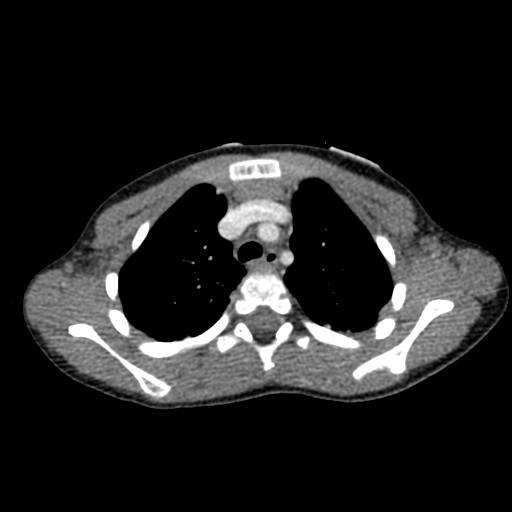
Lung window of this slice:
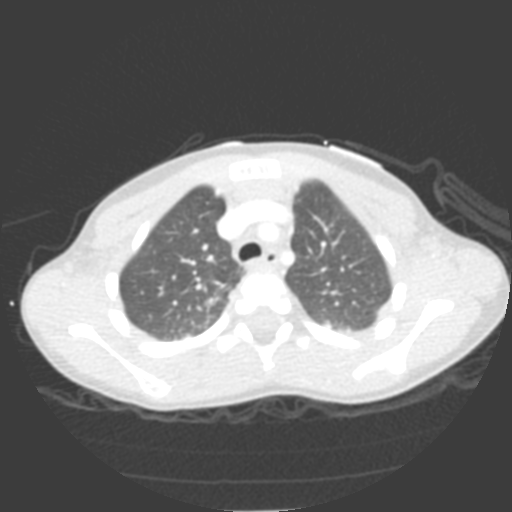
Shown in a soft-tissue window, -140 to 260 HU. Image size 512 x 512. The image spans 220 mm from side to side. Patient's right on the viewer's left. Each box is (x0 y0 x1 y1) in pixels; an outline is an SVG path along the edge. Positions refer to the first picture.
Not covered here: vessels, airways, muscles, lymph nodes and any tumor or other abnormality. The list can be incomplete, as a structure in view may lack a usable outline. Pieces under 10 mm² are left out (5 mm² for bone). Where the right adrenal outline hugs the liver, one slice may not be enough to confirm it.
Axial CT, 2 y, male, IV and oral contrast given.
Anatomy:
| Structure | Location |
|---|---|
| Vertebral canal | (248 308 278 336) |
| Right lung | outline M201 184L211 186L225 200V212L216 224L217 232L230 244V253L243 274L229 293L220 315L209 327L196 335L157 339L136 327L126 316L118 288L120 272L157 221L189 190Z; area 23.4 cm² |
| Left lung | outline M309 180H318L331 190L365 229L385 262L391 293L377 310L375 320L363 329L334 327L329 321H315L284 280L296 258L290 246L294 232L292 204L301 184Z; area 20.0 cm² |
| Thymus | (229 179 291 201); area 2.2 cm² |
| Esophagus | (248 249 278 268) |
| Bone | outline M78 323H83L91 326L99 337L115 353L132 365L152 375L158 380L164 382L170 387L168 391L161 396L147 393L141 387L140 383L135 376L116 356L113 355L106 348L92 339L82 336H73L69 332V327Z; (105 273 117 299); (109 310 128 335); (132 222 148 249); outline M225 314L228 318L226 325L215 337L208 342L194 345L191 347H186L176 353L163 357H153L144 353L140 349V346L145 342H180L187 338H194L199 336L212 327Z; (217 336 236 351); (229 159 280 179); (234 323 252 341); (236 276 290 313); outline M285 323H289L291 325V330L287 338L277 345L271 353L270 360L273 365L270 368L265 369L264 362L260 356L257 347L261 348L273 344L277 339V331Z; (298 338 307 346); outline M307 322L327 328L333 332L351 338L358 343V346L353 348L341 347L321 341L317 339L309 330L306 325Z; outline M436 299L449 300L453 303V307L449 311L433 318L416 336L407 351L405 357V368L403 371L400 373H394L384 366L373 369L358 379L354 377V371L362 364L400 344L414 328L427 304Z; (375 318 394 338); (376 236 394 264); (392 283 406 310) |
| Body surface (skin) | outline M232 143L323 146L351 152L375 163L403 184L440 224L483 247L499 262L510 279V302L503 314L476 345L445 368L407 389L366 401L342 402L276 394L212 406L155 408L112 397L66 375L43 353L26 324L23 301L32 279L74 242L95 210L119 188L177 158Z |